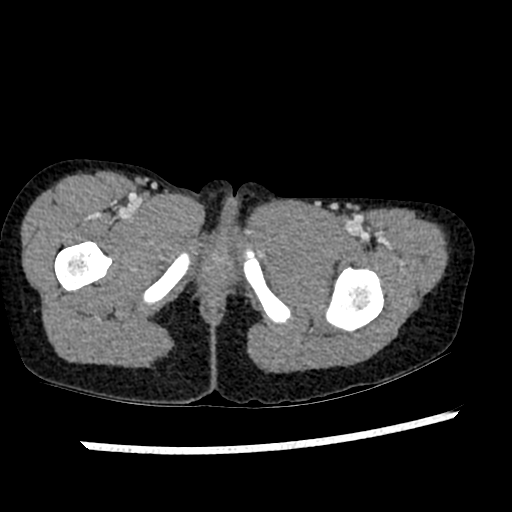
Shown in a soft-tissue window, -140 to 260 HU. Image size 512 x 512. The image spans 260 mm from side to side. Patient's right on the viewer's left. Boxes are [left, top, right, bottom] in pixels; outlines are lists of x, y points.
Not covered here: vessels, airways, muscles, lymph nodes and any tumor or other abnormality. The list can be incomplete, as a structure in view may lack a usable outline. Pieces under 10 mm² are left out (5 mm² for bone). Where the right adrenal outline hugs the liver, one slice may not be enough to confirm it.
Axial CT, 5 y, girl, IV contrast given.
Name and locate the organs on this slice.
The right proximal femur is at outline 85,241 94,242 103,255 111,260 111,264 101,278 76,289 67,290 58,280 54,270 56,256 62,249. Left proximal femur: outline 348,267 374,272 378,277 383,299 381,310 377,316 354,329 335,325 326,316 338,277. The other bones are at outline 184,253 187,255 189,262 187,265 187,269 183,275 163,297 154,302 146,301 144,299 144,294 146,290 166,272 180,255; outline 248,251 253,253 253,256 258,262 265,284 268,289 289,310 289,317 285,321 276,322 266,313 255,290 247,279 244,271 244,263 249,259 246,253. The outer skin contour is at outline 75,159 139,166 187,188 215,181 253,183 291,197 378,198 441,206 464,222 474,247 473,265 455,337 437,359 402,377 299,404 238,403 209,397 184,406 152,406 103,399 51,385 36,376 25,363 1,299 1,220 22,188 37,173 52,164.